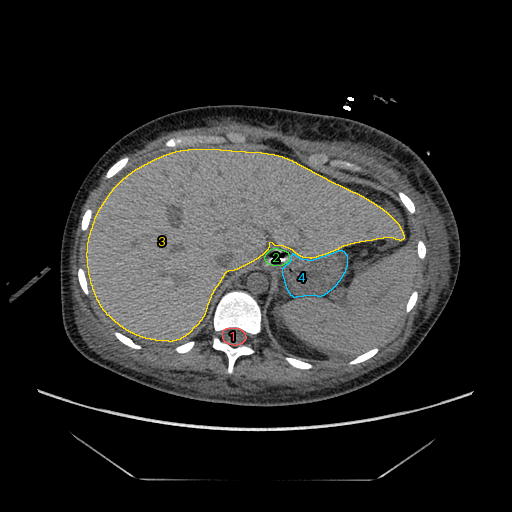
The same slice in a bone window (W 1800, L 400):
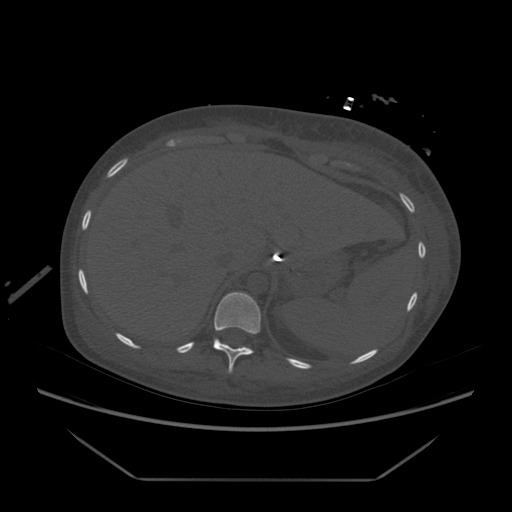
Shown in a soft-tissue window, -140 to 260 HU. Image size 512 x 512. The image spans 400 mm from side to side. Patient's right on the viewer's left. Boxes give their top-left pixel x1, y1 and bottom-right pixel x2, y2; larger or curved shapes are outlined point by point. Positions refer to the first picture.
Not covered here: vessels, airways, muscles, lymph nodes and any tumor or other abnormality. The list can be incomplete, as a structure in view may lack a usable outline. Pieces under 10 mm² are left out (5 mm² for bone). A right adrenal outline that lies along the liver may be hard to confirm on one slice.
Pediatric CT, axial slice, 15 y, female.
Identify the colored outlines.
1: spinal canal
2: esophagus
3: liver
4: stomach
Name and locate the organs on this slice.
- Liver: outline [188, 149, 261, 152, 292, 160, 382, 208, 399, 224, 404, 238, 384, 237, 355, 242, 311, 258, 270, 242, 268, 249, 258, 258, 224, 274, 211, 295, 204, 316, 188, 334, 172, 341, 136, 335, 107, 315, 96, 299, 87, 267, 88, 237, 99, 208, 123, 178, 156, 158]
- Spinal canal: x1=222 y1=327 x2=246 y2=345
- Esophagus: x1=264 y1=248 x2=289 y2=265
- Spleen: outline [401, 248, 415, 251, 412, 286, 401, 317, 376, 347, 351, 354, 329, 351, 297, 336, 281, 319, 280, 306, 303, 297, 324, 298, 338, 306, 347, 306, 350, 282]
- Stomach: x1=282 y1=250 x2=347 y2=297
- Skeleton: x1=78 y1=270 x2=87 y2=292; x1=82 y1=211 x2=91 y2=229; outline [123, 159, 126, 159, 127, 161, 124, 166, 109, 177, 107, 174, 111, 167]; x1=116 y1=334 x2=137 y2=347; x1=168 y1=140 x2=174 y2=145; x1=177 y1=342 x2=193 y2=353; x1=214 y1=292 x2=259 y2=333; outline [216, 339, 232, 348, 244, 346, 251, 349, 252, 352, 246, 355, 239, 355, 235, 359, 231, 370, 229, 370, 227, 354, 224, 351, 214, 347, 214, 340]; x1=288 y1=358 x2=309 y2=369; x1=352 y1=350 x2=376 y2=363; x1=400 y1=194 x2=413 y2=211; x1=406 y1=293 x2=417 y2=310; x1=418 y1=242 x2=425 y2=257
- Outer skin contour: outline [202, 106, 260, 106, 349, 118, 392, 136, 424, 161, 455, 220, 459, 237, 459, 266, 451, 294, 437, 319, 414, 351, 393, 371, 360, 389, 323, 401, 273, 407, 231, 405, 188, 399, 147, 387, 94, 363, 71, 342, 62, 317, 60, 255, 66, 221, 82, 183, 106, 151, 133, 130, 167, 114]